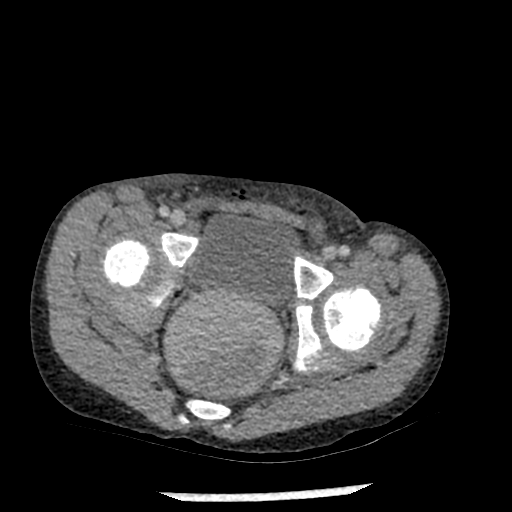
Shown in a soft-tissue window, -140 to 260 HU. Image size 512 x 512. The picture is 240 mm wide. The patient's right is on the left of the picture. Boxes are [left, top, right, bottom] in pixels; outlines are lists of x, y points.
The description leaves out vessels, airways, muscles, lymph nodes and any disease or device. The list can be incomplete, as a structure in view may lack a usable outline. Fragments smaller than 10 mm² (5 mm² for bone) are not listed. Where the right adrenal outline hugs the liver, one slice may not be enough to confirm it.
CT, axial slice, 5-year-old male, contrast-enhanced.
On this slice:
Right femoral head at [105, 241, 148, 285]; 3.3 cm². Rectum: outline 215,288 237,290 256,299 274,313 283,331 284,345 273,371 259,388 247,395 221,399 194,395 174,381 166,365 163,338 168,322 189,298; 23.3 cm². The urinary bladder is at outline 215,214 275,222 290,227 296,233 298,243 293,256 293,288 285,302 275,306 241,289 190,281 206,224; 15.9 cm². The left femoral head is at outline 360,288 367,290 373,296 379,307 379,316 376,324 371,329 371,337 365,345 357,349 343,348 336,345 328,334 324,322 324,306 334,294; 5.9 cm². The other bones are at [149, 291, 167, 305]; [161, 233, 197, 266]; [180, 416, 187, 422]; [187, 400, 229, 419]; [294, 257, 333, 299]; outline 301,305 311,306 312,308 310,318 311,326 313,331 319,338 321,347 316,351 315,355 311,354 303,359 304,366 306,368 304,370 298,369 295,365 299,343 299,327 296,309 298,306. The skin surface is at outline 166,173 222,175 306,186 334,198 362,217 395,225 419,239 437,260 449,298 443,357 424,394 389,423 355,433 320,449 275,455 235,453 188,441 155,437 84,417 62,404 40,374 30,333 32,283 46,234 60,210 84,190 115,180.